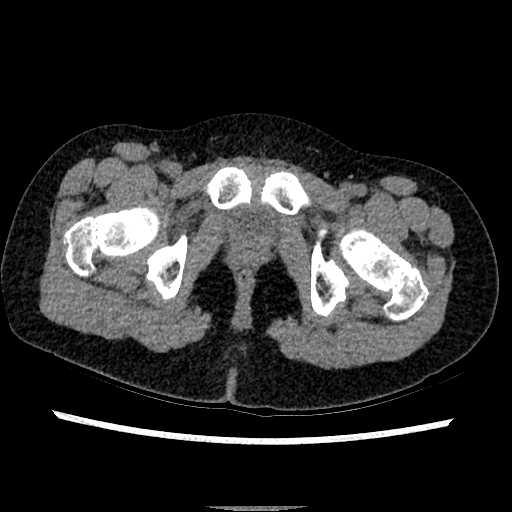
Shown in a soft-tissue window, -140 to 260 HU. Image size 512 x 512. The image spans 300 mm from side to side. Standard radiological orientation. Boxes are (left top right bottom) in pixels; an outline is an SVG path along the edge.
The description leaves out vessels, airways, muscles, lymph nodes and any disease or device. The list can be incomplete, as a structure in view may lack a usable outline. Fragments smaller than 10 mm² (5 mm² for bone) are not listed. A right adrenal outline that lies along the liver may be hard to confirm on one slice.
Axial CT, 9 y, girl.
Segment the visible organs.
Right proximal femur: outline M133 208L149 210L155 216L158 226L154 237L144 246L125 254L105 253L97 245L91 252L94 270L89 275L76 272L66 256L68 245L65 235L68 230L85 218H95Z; 12.9 cm². The urinary bladder is at (230 204 275 254); 6.6 cm². Uterus and cervix at (235 254 257 266). Rectum: (237 269 253 291). The left proximal femur is at outline M357 230L369 232L375 236L419 273L427 290V296L410 315L400 319L391 318L385 312L384 305L391 298L392 289H382L368 281L346 260L341 247L342 240L347 233Z; 13.4 cm². The other bones are at (147 236 187 299); (207 167 251 208); (261 172 308 214); (310 243 348 315). Skin surface at outline M240 113L273 114L298 120L356 150L411 160L434 168L463 190L485 226L498 274L493 317L484 334L466 355L421 383L380 399L332 409L278 411L197 403L150 393L64 361L28 345L17 336L1 298V248L26 188L47 159L70 139L99 126L131 124L177 129L210 118Z.